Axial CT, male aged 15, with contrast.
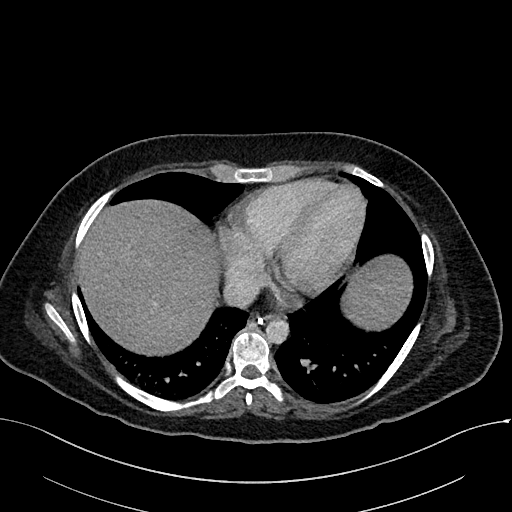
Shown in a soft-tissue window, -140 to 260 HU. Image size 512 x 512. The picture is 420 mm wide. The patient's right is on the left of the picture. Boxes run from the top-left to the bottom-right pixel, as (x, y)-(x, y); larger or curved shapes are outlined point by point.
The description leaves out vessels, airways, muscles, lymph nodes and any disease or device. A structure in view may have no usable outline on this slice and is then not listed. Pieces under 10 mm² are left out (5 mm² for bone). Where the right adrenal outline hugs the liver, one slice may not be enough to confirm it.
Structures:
[{"structure": "liver", "location": ["outline (138, 200) (158, 200) (185, 210) (211, 232) (219, 253) (216, 301) (206, 324) (189, 345) (164, 355) (140, 354) (117, 343) (95, 320) (80, 282) (80, 251) (92, 225) (107, 209)", "outline (383, 254) (394, 254) (402, 258) (411, 273) (412, 292) (403, 312) (399, 316) (393, 311) (381, 309) (343, 312) (340, 303) (351, 279) (365, 263)"]},
{"structure": "right lung", "location": ["outline (223, 308) (236, 308) (245, 312) (245, 324) (229, 337) (227, 353) (218, 373) (202, 389) (183, 397) (169, 389) (163, 392) (156, 387) (156, 381) (149, 387) (140, 371) (132, 376) (125, 369) (118, 368) (98, 346) (87, 319) (88, 314) (110, 340) (127, 352) (146, 358) (163, 359) (190, 347) (200, 337) (212, 315) with a hole (181, 369) (188, 375) (186, 378) (177, 375) with a hole (166, 375) (170, 377) (168, 384) (162, 379)", "outline (167, 172) (193, 174) (222, 184) (239, 184) (242, 189) (208, 221) (204, 221) (182, 205) (166, 199) (143, 197) (113, 202) (113, 198) (127, 186)"]},
{"structure": "heart", "location": ["outline (318, 174) (351, 181) (367, 199) (359, 241) (350, 265) (333, 283) (294, 311) (271, 309) (263, 288) (255, 302) (247, 307) (228, 304) (223, 297) (223, 264) (216, 236) (216, 225) (225, 209) (250, 190)"]},
{"structure": "spinal canal", "location": ["(241, 365)-(259, 378)"]},
{"structure": "esophagus", "location": ["(255, 314)-(272, 328)"]},
{"structure": "left lung", "location": ["outline (353, 176) (384, 190) (415, 227) (427, 275) (425, 299) (413, 328) (373, 383) (349, 397) (314, 401) (301, 395) (285, 380) (276, 362) (276, 352) (292, 335) (289, 316) (304, 312) (309, 303) (333, 287) (339, 292) (337, 307) (340, 316) (366, 334) (378, 333) (390, 329) (404, 315) (414, 293) (414, 275) (402, 256) (383, 251) (361, 262) (357, 259) (368, 198) (351, 179) with a hole (301, 357) (308, 357) (318, 366) (307, 374) (299, 363)"]},
{"structure": "spleen", "location": ["(347, 311)-(398, 330)"]},
{"structure": "bones", "location": ["outline (50, 306) (54, 309) (65, 324) (71, 334) (73, 339) (72, 340) (49, 315) (48, 308)", "outline (74, 294) (79, 300) (83, 310) (89, 340) (87, 340) (82, 333) (74, 313) (72, 305) (72, 296)", "outline (109, 192) (110, 194) (106, 201) (77, 245) (76, 236) (80, 224) (85, 215) (101, 197)", "outline (118, 378) (152, 396) (182, 406) (190, 402) (195, 402) (205, 397) (209, 393) (211, 393) (211, 399) (209, 401) (194, 403) (186, 407) (181, 407) (179, 409) (164, 411) (156, 409) (129, 394) (118, 383)", "outline (245, 332) (256, 333) (265, 340) (268, 348) (267, 361) (269, 365) (265, 372) (262, 373) (253, 363) (248, 363) (242, 368) (240, 375) (251, 380) (263, 375) (270, 384) (274, 384) (279, 389) (280, 400) (261, 385) (254, 388) (237, 385) (221, 397) (216, 398) (214, 396) (216, 389) (225, 380) (233, 377) (236, 372) (233, 345) (236, 338)", "(235, 168)-(271, 181)", "(246, 394)-(251, 403)", "outline (355, 168) (358, 168) (373, 176) (378, 179) (382, 184) (376, 185) (362, 176) (353, 173)", "outline (418, 325) (419, 330) (417, 336) (402, 362) (388, 380) (378, 390) (367, 397) (394, 361) (412, 331)", "(422, 235)-(433, 274)"]},
{"structure": "skin surface", "location": ["outline (273, 132) (339, 132) (378, 142) (410, 158) (443, 189) (485, 263) (501, 311) (503, 328) (499, 348) (493, 362) (476, 383) (412, 415) (344, 437) (313, 443) (242, 443) (193, 435) (160, 435) (131, 427) (91, 411) (0, 360) (1, 273) (42, 211) (73, 176) (101, 156) (147, 138) (169, 134)"]}]